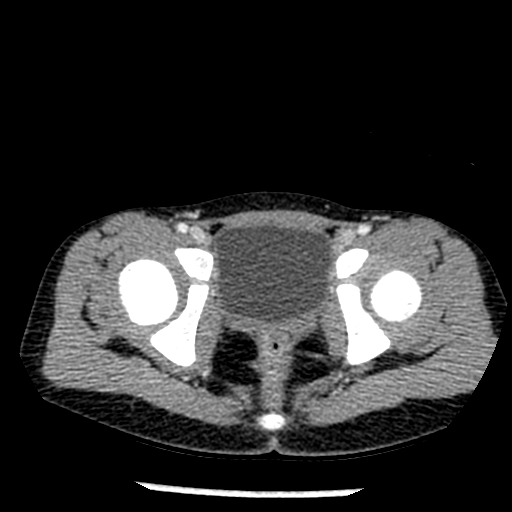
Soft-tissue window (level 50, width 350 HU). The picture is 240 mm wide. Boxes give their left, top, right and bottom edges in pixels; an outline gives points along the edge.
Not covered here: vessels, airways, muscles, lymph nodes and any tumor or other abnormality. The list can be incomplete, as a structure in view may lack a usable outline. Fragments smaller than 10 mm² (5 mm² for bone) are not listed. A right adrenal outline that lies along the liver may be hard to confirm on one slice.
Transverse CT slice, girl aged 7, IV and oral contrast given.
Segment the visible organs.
[{"structure": "right femoral head", "location": ["outline (142, 260) (155, 262) (163, 267) (169, 274) (175, 293) (175, 303) (171, 311) (161, 319) (150, 322) (139, 322) (129, 318) (124, 312) (116, 292) (117, 281) (122, 270) (128, 265)"], "area": "6.5 cm²"},
{"structure": "urinary bladder", "location": ["outline (251, 224) (319, 230) (329, 237) (332, 247) (329, 295) (317, 312) (298, 321) (276, 325) (246, 323) (219, 313) (215, 299) (214, 238) (225, 228)"], "area": "23.4 cm²"},
{"structure": "rectum", "location": ["left=258, top=330, right=292, bottom=408"], "area": "4.7 cm²"},
{"structure": "left femoral head", "location": ["left=373, top=271, right=419, bottom=316"], "area": "3.7 cm²"},
{"structure": "other bones", "location": ["outline (192, 284) (205, 284) (208, 289) (195, 331) (195, 359) (189, 365) (183, 366) (167, 358) (155, 348) (151, 344) (150, 338) (153, 334) (178, 318) (185, 309) (189, 288)", "left=175, top=248, right=213, bottom=280", "left=262, top=414, right=282, bottom=428", "left=336, top=248, right=367, bottom=278", "outline (345, 283) (350, 283) (359, 289) (361, 307) (390, 341) (389, 346) (377, 355) (366, 361) (353, 364) (347, 358) (348, 332) (336, 291) (339, 285)", "left=397, top=315, right=406, bottom=321"]},
{"structure": "skin surface", "location": ["outline (255, 191) (296, 192) (358, 208) (421, 214) (457, 230) (482, 251) (501, 286) (505, 310) (483, 372) (464, 403) (443, 427) (401, 445) (337, 458) (216, 455) (177, 449) (122, 433) (62, 409) (41, 393) (24, 361) (22, 337) (46, 266) (72, 232) (96, 218) (119, 210) (187, 204)"]}]